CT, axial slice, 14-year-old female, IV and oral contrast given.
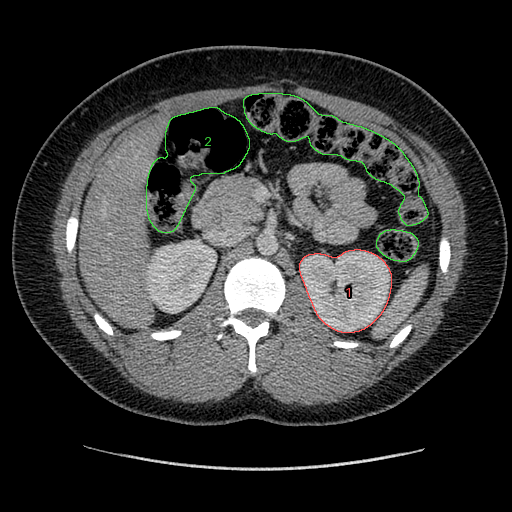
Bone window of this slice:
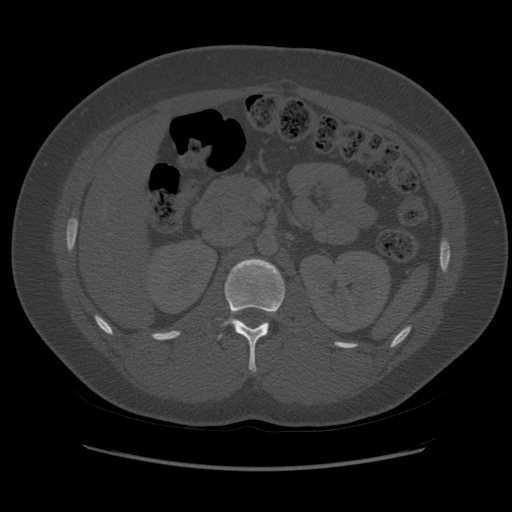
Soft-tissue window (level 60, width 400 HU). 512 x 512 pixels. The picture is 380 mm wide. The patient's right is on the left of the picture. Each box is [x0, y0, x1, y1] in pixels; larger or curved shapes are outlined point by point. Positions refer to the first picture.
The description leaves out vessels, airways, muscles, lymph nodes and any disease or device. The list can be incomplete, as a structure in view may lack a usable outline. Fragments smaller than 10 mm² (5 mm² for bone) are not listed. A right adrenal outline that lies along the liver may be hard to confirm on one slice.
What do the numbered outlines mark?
1: left kidney
2: large intestine
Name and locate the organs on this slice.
[{"structure": "spinal canal", "location": ["[242, 308, 263, 326]"]},
{"structure": "liver", "location": ["outline 166,119 164,133 145,179 141,208 149,235 144,285 152,315 146,325 132,329 111,319 84,288 79,267 81,216 92,183 115,151 136,131"]},
{"structure": "spleen", "location": ["outline 425,264 428,271 427,284 411,313 386,337 380,340 374,339 371,336 372,326 385,312 404,279 417,266"]},
{"structure": "pancreas", "location": ["outline 251,178 259,182 264,187 267,194 267,202 263,214 260,219 253,225 240,227 223,226 221,224 222,220 239,201 244,192 247,181"]},
{"structure": "duodenum", "location": ["outline 237,175 240,176 243,181 241,195 239,198 217,219 201,228 195,228 192,225 191,212 201,195 218,178 222,176"]},
{"structure": "small intestine", "location": ["outline 304,162 340,165 352,176 365,181 364,199 377,214 374,221 363,228 352,242 331,244 319,241 293,220 290,213 292,195 289,178 294,167"]},
{"structure": "large intestine", "location": ["outline 208,107 217,107 240,121 249,138 247,153 238,166 224,173 192,176 190,180 195,190 178,225 170,232 158,231 148,218 146,185 152,163 167,155 165,131 168,122 174,116", "outline 258,93 297,96 319,114 332,115 343,122 361,126 394,143 417,174 418,195 425,204 427,216 419,223 406,225 398,213 404,196 390,184 372,177 360,161 336,154 322,154 310,145 307,136 286,141 275,133 266,133 253,126 244,113 243,99", "[376, 229, 418, 261]"]},
{"structure": "right kidney", "location": ["outline 185,240 197,240 206,244 217,252 217,258 200,296 180,311 167,313 155,304 148,290 146,267 157,250"]},
{"structure": "left kidney", "location": ["outline 354,249 371,252 385,262 391,273 391,288 383,311 370,325 359,331 341,332 325,324 316,314 300,275 299,263 308,254 336,257"]},
{"structure": "skeleton", "location": ["[66, 218, 77, 250]", "outline 96,314 101,317 111,327 111,334 105,332 97,324 94,317", "[152, 330, 180, 340]", "[218, 334, 221, 338]", "outline 250,258 265,260 275,266 280,273 285,292 283,300 275,312 248,307 232,313 227,306 229,304 224,293 224,284 228,274 238,262", "outline 232,318 241,320 247,326 252,328 257,327 265,321 268,323 267,333 264,336 261,336 255,343 254,351 256,370 254,372 248,368 250,348 247,339 241,334 237,333 234,326 231,323 228,322 224,324", "[334, 341, 357, 348]", "outline 408,325 411,327 407,335 398,344 391,347 390,344 394,336 400,330", "[439, 240, 450, 271]"]},
{"structure": "outer skin contour", "location": ["outline 230,45 339,52 375,62 405,76 428,92 455,118 475,145 491,176 509,237 509,259 497,307 486,327 465,350 410,396 385,411 333,425 282,425 261,419 219,425 187,425 141,415 108,401 85,384 43,340 22,306 12,269 14,217 28,170 51,132 92,92 147,60 180,50"]}]